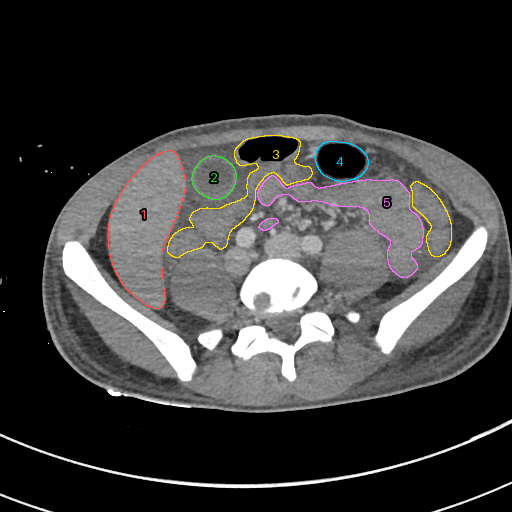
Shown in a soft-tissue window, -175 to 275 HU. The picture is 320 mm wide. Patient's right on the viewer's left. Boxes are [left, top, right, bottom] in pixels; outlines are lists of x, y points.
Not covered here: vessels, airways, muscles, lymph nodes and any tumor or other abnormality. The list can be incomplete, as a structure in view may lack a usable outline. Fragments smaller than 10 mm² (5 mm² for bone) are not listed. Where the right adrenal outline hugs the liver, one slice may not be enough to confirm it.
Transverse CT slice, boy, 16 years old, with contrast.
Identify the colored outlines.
1: liver
2: gallbladder
3: large intestine
4: stomach
5: small intestine
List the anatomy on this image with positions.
[{"structure": "liver", "location": ["outline 167,150 174,151 179,159 185,188 161,252 165,300 161,307 153,308 128,291 116,274 108,248 108,223 114,204 131,177 150,158"]},
{"structure": "gallbladder", "location": ["[191, 155, 236, 199]"]},
{"structure": "stomach", "location": ["[314, 141, 368, 181]"]},
{"structure": "small intestine", "location": ["outline 271,175 286,188 306,182 319,188 366,179 399,181 409,192 409,208 419,217 423,228 422,243 411,252 417,269 407,277 392,271 387,259 390,241 371,226 369,214 362,207 332,205 316,200 297,201 288,194 279,195 269,205 262,204 257,192", "[258, 218, 278, 230]"]},
{"structure": "large intestine", "location": ["outline 264,135 298,139 300,146 294,161 309,166 311,176 286,185 275,173 269,173 255,190 252,210 231,230 225,247 219,249 211,242 206,242 202,247 179,257 170,255 167,252 170,238 178,230 193,226 189,220 193,211 206,207 219,208 247,194 247,177 258,167 255,163 239,165 234,150 243,140", "outline 415,181 426,185 437,195 445,207 450,219 450,245 445,253 440,256 433,256 430,254 426,242 426,235 431,226 412,206 412,191 410,185"]},
{"structure": "bones", "location": ["outline 69,241 76,241 82,246 101,276 120,298 184,342 195,364 189,380 179,378 165,356 140,329 104,305 65,273 62,254 64,246", "[198, 330, 221, 349]", "outline 312,312 324,313 329,318 333,327 333,334 329,341 316,340 308,342 294,353 295,378 292,381 282,374 282,357 275,352 260,352 247,359 233,353 232,346 237,341 240,330 248,326 261,326 269,338 274,338 292,346 301,335 301,318 307,313", "outline 273,258 288,259 300,265 314,278 317,287 303,305 289,311 284,309 280,312 268,312 266,310 271,305 271,298 264,291 254,296 253,309 242,301 240,292 250,272 260,263", "[348, 313, 358, 321]", "outline 480,227 485,229 487,238 485,247 478,259 462,276 436,296 415,317 388,353 382,351 376,341 376,336 384,315 433,281"]},
{"structure": "skin surface", "location": ["outline 274,114 331,114 401,132 447,150 487,181 510,228 511,313 510,322 498,340 473,365 445,381 384,397 291,411 252,413 172,406 86,379 57,350 47,327 42,302 46,247 63,207 88,179 105,166 166,132 218,120"]}]